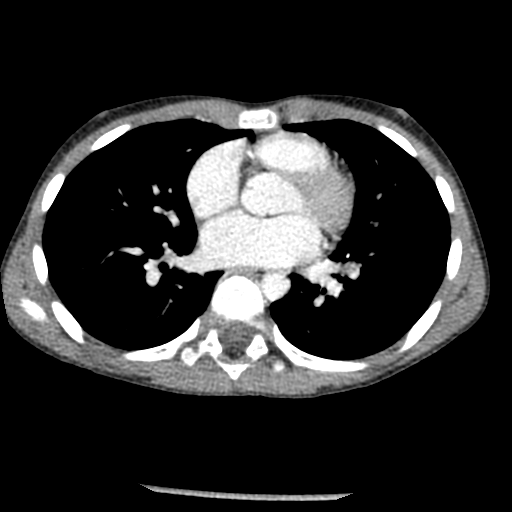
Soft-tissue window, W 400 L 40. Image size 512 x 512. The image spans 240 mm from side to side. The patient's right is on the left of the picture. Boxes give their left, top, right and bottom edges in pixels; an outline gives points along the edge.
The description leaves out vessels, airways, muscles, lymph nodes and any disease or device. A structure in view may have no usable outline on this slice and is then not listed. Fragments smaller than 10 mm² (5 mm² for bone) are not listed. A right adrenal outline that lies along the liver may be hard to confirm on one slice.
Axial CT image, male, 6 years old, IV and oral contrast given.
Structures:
Right lung: outline (182, 119) (249, 133) (217, 143) (195, 160) (185, 181) (185, 195) (197, 232) (193, 248) (189, 253) (179, 255) (164, 241) (161, 252) (149, 256) (142, 265) (145, 282) (154, 287) (162, 276) (160, 267) (163, 264) (170, 269) (201, 276) (216, 271) (220, 275) (205, 309) (180, 334) (152, 347) (116, 347) (85, 330) (54, 289) (42, 243) (46, 216) (68, 175) (89, 155) (140, 126) with a hole (154, 205) (172, 209) (180, 224) (174, 227) (165, 216) (153, 211) with a hole (135, 245) (144, 251) (141, 256) (121, 250)
Heart: outline (276, 131) (302, 133) (315, 138) (328, 147) (349, 172) (354, 184) (354, 197) (341, 237) (324, 256) (304, 268) (205, 264) (199, 259) (198, 227) (186, 189) (192, 167) (218, 144)
Spinal canal: left=220, top=322, right=250, bottom=353
Esophagus: left=232, top=267, right=266, bottom=282
Left lung: outline (334, 119) (365, 124) (414, 158) (433, 181) (447, 212) (450, 228) (445, 272) (426, 309) (391, 345) (352, 359) (331, 359) (300, 349) (283, 335) (270, 313) (271, 304) (289, 291) (293, 274) (324, 290) (313, 300) (317, 307) (326, 296) (336, 297) (342, 290) (336, 275) (352, 280) (360, 275) (360, 263) (336, 261) (330, 257) (352, 218) (356, 192) (353, 174) (344, 159) (325, 142) (304, 131) (288, 128) (292, 124)
Skeleton: left=21, top=299, right=45, bottom=319; left=32, top=245, right=47, bottom=283; left=41, top=173, right=63, bottom=211; outline (53, 302) (57, 302) (62, 305) (77, 322) (81, 329) (81, 342) (74, 339) (58, 321) (52, 308); left=91, top=124, right=129, bottom=149; outline (198, 319) (199, 324) (195, 336) (187, 341) (183, 341) (170, 357) (152, 361) (133, 360) (126, 357) (126, 354) (154, 348) (170, 342) (183, 334); outline (211, 330) (214, 330) (217, 334) (217, 340) (221, 346) (221, 351) (215, 358) (208, 351) (205, 351) (200, 354) (191, 365) (186, 363) (182, 358) (182, 353) (184, 350) (188, 348) (194, 354) (197, 354) (199, 351) (200, 343) (207, 337); left=212, top=276, right=263, bottom=328; left=218, top=362, right=248, bottom=379; left=239, top=108, right=276, bottom=128; left=246, top=335, right=267, bottom=359; outline (275, 325) (285, 340) (306, 354) (327, 360) (363, 363) (365, 365) (360, 369) (352, 371) (322, 371) (298, 365) (294, 363) (276, 344) (273, 334) (273, 328); left=275, top=365, right=282, bottom=370; outline (380, 126) (389, 128) (404, 137) (415, 150) (416, 154) (412, 155) (406, 151) (383, 133) (379, 128); outline (437, 301) (440, 302) (440, 308) (430, 326) (414, 344) (406, 349) (401, 350) (410, 330) (425, 312); left=436, top=176, right=454, bottom=211; left=447, top=238, right=462, bottom=279
Outer skin contour: outline (308, 94) (351, 96) (393, 106) (412, 117) (441, 148) (468, 198) (489, 271) (487, 302) (468, 329) (436, 352) (383, 380) (308, 398) (203, 396) (145, 387) (61, 361) (30, 344) (15, 330) (1, 303) (1, 252) (48, 163) (83, 124) (106, 110) (166, 96) (201, 95) (259, 102)